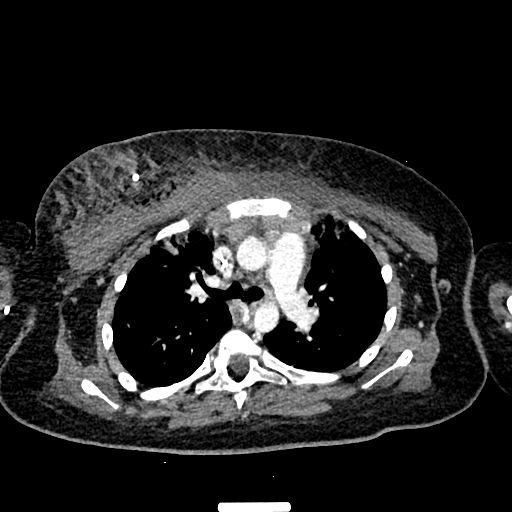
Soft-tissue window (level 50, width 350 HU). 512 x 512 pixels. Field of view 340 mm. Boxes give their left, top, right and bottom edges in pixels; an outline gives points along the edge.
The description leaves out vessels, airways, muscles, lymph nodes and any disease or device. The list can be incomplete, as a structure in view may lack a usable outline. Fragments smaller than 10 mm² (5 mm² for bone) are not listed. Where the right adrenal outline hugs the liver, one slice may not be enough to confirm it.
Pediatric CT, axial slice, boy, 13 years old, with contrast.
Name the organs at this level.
Right lung, thymus, spinal canal, esophagus and left lung.
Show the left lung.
Outline (331, 225) (336, 232) (347, 230) (353, 233) (372, 252) (385, 286) (386, 308) (376, 337) (353, 362) (336, 370) (315, 371) (282, 361) (268, 349) (264, 337) (283, 320) (293, 323) (295, 329) (306, 336) (318, 319) (320, 310) (311, 303) (313, 295) (305, 282) (318, 246) (316, 231) (324, 231).
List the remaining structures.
- Right lung: outline (193, 234) (206, 238) (213, 246) (210, 269) (195, 264) (189, 270) (189, 283) (183, 289) (189, 300) (202, 304) (210, 297) (208, 290) (225, 291) (234, 283) (244, 292) (253, 290) (254, 297) (228, 297) (223, 301) (231, 317) (230, 326) (189, 375) (168, 385) (148, 385) (139, 381) (118, 357) (114, 346) (114, 309) (130, 272) (154, 246) (167, 255) (176, 256) (181, 247) (185, 248) (190, 243)
- Thymus: outline (262, 216) (277, 217) (290, 224) (298, 225) (299, 228) (295, 231) (282, 231) (278, 229) (257, 229) (250, 231) (235, 243) (230, 242) (226, 234) (226, 229) (229, 226) (250, 218)
- Spinal canal: outline (237, 357) (245, 358) (248, 363) (247, 370) (243, 373) (237, 373) (231, 368) (230, 364) (232, 360)
- Esophagus: outline (233, 304) (239, 305) (243, 312) (243, 319) (239, 325) (236, 325) (234, 323) (230, 312) (230, 307)
- Skeleton: outline (85, 379) (89, 380) (111, 402) (116, 404) (117, 407) (114, 408) (107, 401) (98, 395) (89, 394) (84, 391) (81, 386) (81, 383); outline (104, 324) (108, 324) (112, 331) (111, 344) (107, 349) (103, 344) (101, 335) (101, 331); left=114, top=274, right=126, bottom=291; outline (121, 372) (125, 372) (133, 378) (135, 382) (134, 390) (128, 390) (120, 383) (118, 376); outline (207, 355) (209, 356) (208, 372) (197, 377) (188, 384) (183, 385) (164, 398) (147, 400) (141, 396) (143, 392) (153, 388) (167, 387) (185, 380) (191, 376) (203, 363); outline (182, 220) (186, 220) (188, 223) (189, 226) (186, 229) (173, 232) (169, 235) (165, 235) (158, 239) (156, 238) (158, 233) (163, 229); outline (234, 330) (239, 330) (244, 333) (252, 341) (255, 340) (254, 343) (261, 351) (258, 354) (246, 354) (242, 352) (231, 353) (225, 367) (227, 375) (232, 380) (239, 383) (250, 369) (250, 359) (254, 359) (261, 368) (272, 373) (263, 374) (259, 372) (258, 373) (264, 378) (263, 379) (256, 380) (241, 389) (245, 392) (246, 396) (240, 407) (238, 407) (234, 397) (238, 393) (237, 391) (230, 391) (222, 388) (204, 389) (198, 393) (196, 387) (208, 380) (216, 372) (212, 358) (215, 359) (218, 356) (220, 342) (225, 335); outline (270, 198) (276, 198) (289, 204) (290, 207) (287, 210) (286, 215) (284, 217) (280, 216) (277, 213) (272, 215) (264, 215) (260, 213) (246, 215) (241, 214) (238, 217) (231, 217) (231, 212) (227, 207) (229, 204) (241, 200) (264, 200); outline (264, 351) (280, 362) (288, 366) (291, 366) (295, 369) (307, 372) (334, 374) (337, 377) (329, 382) (298, 384) (294, 379) (291, 379) (280, 371) (266, 365) (262, 357); left=349, top=221, right=365, bottom=238; outline (374, 345) (379, 346) (377, 353) (368, 363) (361, 366) (360, 358) (363, 353); outline (406, 349) (410, 350) (412, 353) (412, 357) (406, 365) (397, 366) (390, 369) (370, 385) (367, 387) (363, 387) (364, 384) (392, 366) (403, 351); left=382, top=264, right=392, bottom=282; left=384, top=307, right=396, bottom=330; left=507, top=296, right=510, bottom=312
- Outer skin contour: outline (184, 128) (303, 134) (369, 148) (408, 166) (437, 187) (459, 210) (477, 243) (510, 241) (510, 394) (490, 383) (460, 413) (433, 425) (390, 431) (355, 443) (234, 455) (182, 455) (78, 443) (28, 427) (2, 409) (1, 218) (31, 221) (56, 175) (92, 148) (150, 132)